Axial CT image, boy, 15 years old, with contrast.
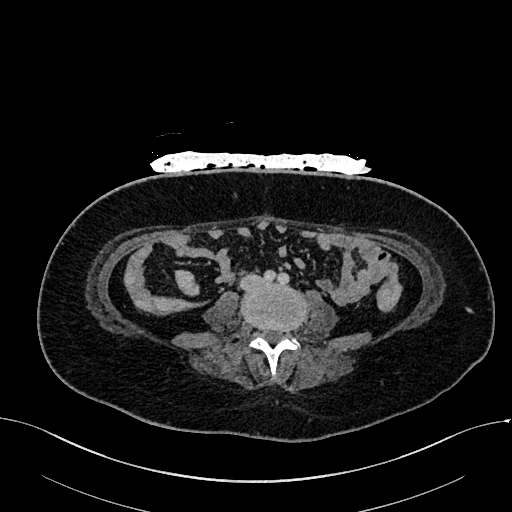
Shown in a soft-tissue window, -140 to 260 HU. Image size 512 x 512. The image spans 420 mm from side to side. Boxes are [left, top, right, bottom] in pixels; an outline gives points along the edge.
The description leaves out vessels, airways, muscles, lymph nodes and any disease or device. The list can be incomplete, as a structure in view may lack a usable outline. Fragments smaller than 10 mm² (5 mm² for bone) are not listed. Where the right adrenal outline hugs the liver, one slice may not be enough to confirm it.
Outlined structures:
[{"structure": "small intestine", "location": ["outline 174,234 188,236 189,239 185,243 187,246 205,248 213,254 216,254 221,248 228,248 226,255 230,262 229,271 236,275 235,280 231,284 224,281 220,265 215,259 208,256 177,255 177,251 174,247 157,239 153,243 153,250 141,262 144,285 145,288 151,292 151,295 133,302 124,286 124,275 130,257 152,240", "[175, 269, 199, 297]", "[209, 230, 222, 238]", "[238, 227, 251, 236]", "[256, 220, 268, 229]", "[277, 226, 286, 232]", "[278, 244, 286, 256]", "[293, 257, 305, 269]", "outline 301,230 368,239 387,251 391,255 388,261 396,263 398,268 397,270 390,269 381,279 371,282 369,284 370,290 358,299 340,306 315,281 328,278 334,289 338,287 345,259 345,250 335,244 330,247 330,251 324,250 315,238 301,236 299,233 with a hole 356,247 360,255 368,262 368,267 358,272 357,281 353,279 350,271 356,264 350,255 350,251"]},
{"structure": "large intestine", "location": ["outline 155,296 180,297 189,302 202,302 208,299 210,301 199,306 188,307 166,314 157,314 149,312 139,308 136,304 140,300 146,300", "[215, 276, 222, 283]", "[377, 272, 401, 313]"]},
{"structure": "bones", "location": ["outline 258,337 263,339 272,349 284,339 290,341 294,339 298,346 295,349 284,349 280,352 277,357 275,372 273,374 270,368 268,358 265,353 261,349 250,345 250,343"]},
{"structure": "skin surface", "location": ["outline 188,149 258,154 331,152 349,154 356,159 363,157 367,160 366,165 372,168 364,176 402,186 440,206 471,239 491,285 495,325 487,352 452,387 426,405 368,429 308,443 166,429 71,389 48,364 38,337 38,296 50,256 64,231 89,204 119,186 154,175 156,173 148,164 155,158"]}]